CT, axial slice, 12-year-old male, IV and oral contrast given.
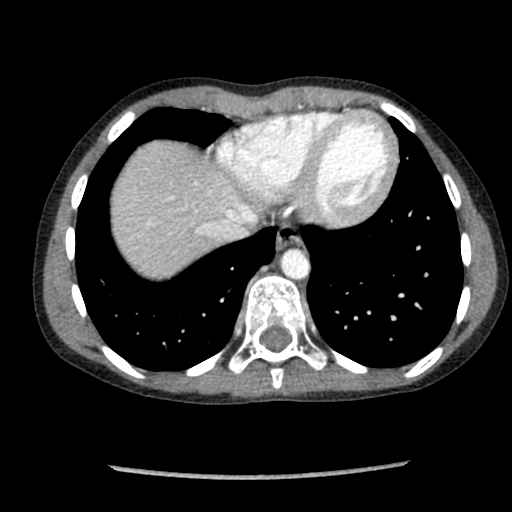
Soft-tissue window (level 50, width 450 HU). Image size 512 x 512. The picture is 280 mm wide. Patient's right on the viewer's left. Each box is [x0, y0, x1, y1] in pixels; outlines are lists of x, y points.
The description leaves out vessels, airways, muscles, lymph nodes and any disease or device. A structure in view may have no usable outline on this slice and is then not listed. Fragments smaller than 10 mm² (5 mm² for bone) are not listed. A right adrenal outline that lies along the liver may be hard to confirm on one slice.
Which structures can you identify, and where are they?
[{"structure": "spinal canal", "location": ["[262, 327, 289, 350]"]},
{"structure": "right lung", "location": ["outline 155,108 217,114 225,118 228,125 206,145 154,137 137,145 124,160 107,195 107,218 109,236 127,268 145,282 167,283 224,246 249,238 265,228 275,231 273,256 248,279 228,339 212,355 183,369 147,369 115,351 101,335 86,307 76,268 76,226 88,180 108,148 137,119"]},
{"structure": "left lung", "location": ["outline 392,119 420,142 443,183 459,236 461,290 451,323 434,347 407,363 376,366 361,363 337,351 320,332 308,302 308,283 313,266 303,232 306,227 322,232 354,228 380,209 390,195 401,161 400,138 392,126"]},
{"structure": "heart", "location": ["outline 336,109 376,113 390,126 397,142 397,162 387,193 379,206 357,223 331,227 268,211 245,197 219,163 217,143 233,130 273,116"]},
{"structure": "esophagus", "location": ["[276, 223, 297, 246]"]},
{"structure": "liver", "location": ["outline 153,141 178,142 208,157 260,220 251,234 216,246 160,279 140,273 127,260 116,240 110,212 112,192 124,167 139,149"]},
{"structure": "bones", "location": ["[65, 227, 74, 259]", "[71, 175, 86, 208]", "[71, 285, 85, 316]", "outline 103,347 109,348 143,377 136,377 131,375 113,364 106,357 102,349", "outline 128,112 133,113 133,119 113,140 110,141 108,139 108,134 112,126", "[187, 353, 220, 376]", "outline 274,274 292,281 297,287 305,316 305,338 323,353 325,363 320,369 314,369 298,355 279,361 257,357 236,373 229,366 230,357 246,333 245,317 250,290 258,280 with a hole 270,325 285,326 292,335 292,341 279,353 271,352 258,341 260,333", "[271, 369, 282, 388]", "[333, 352, 366, 373]", "outline 383,103 390,104 406,114 412,120 415,128 414,130 410,130 397,117 386,112 381,106", "outline 437,348 441,348 440,356 429,367 417,375 410,377 406,376 406,374 419,361", "[444, 175, 460, 207]", "[457, 287, 470, 322]", "[461, 234, 471, 265]"]},
{"structure": "skin surface", "location": ["outline 300,76 348,78 386,88 433,121 467,159 491,200 510,258 510,293 481,346 454,371 423,388 368,399 329,402 204,405 168,401 115,387 63,360 48,344 38,324 32,274 38,225 46,198 65,160 80,139 119,100 153,82 203,77 257,84"]}]